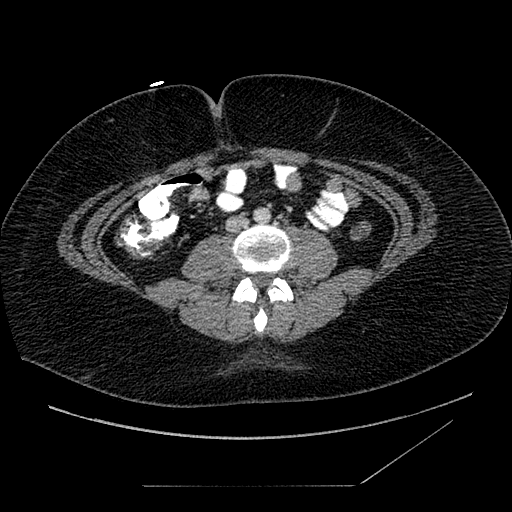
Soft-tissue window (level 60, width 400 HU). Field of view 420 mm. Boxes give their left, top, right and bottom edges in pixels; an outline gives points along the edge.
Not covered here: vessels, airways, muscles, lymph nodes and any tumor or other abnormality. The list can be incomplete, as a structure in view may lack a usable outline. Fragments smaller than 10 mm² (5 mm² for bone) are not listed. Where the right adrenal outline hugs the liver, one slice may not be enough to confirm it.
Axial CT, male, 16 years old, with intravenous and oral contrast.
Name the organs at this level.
Small intestine and large intestine.
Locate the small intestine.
Outline (205, 167) (211, 167) (214, 171) (213, 180) (204, 185) (206, 189) (205, 196) (196, 199) (192, 198) (185, 186) (179, 186) (171, 194) (168, 210) (164, 215) (149, 218) (139, 210) (137, 204) (140, 198) (158, 182) (188, 170); outline (254, 163) (255, 167) (248, 170) (245, 174) (245, 184) (240, 193) (240, 196) (243, 200) (241, 205) (232, 213) (227, 213) (219, 209) (216, 205) (215, 200) (224, 185) (227, 171) (233, 167); outline (274, 161) (296, 162) (300, 165) (297, 171) (302, 185) (302, 188) (300, 190) (288, 192) (276, 186) (276, 170) (272, 166) (272, 163); outline (333, 177) (339, 177) (349, 181) (359, 191) (362, 198) (360, 203) (355, 208) (349, 210) (337, 225) (328, 232) (325, 232) (313, 225) (307, 219) (306, 214) (314, 205) (316, 197) (325, 181).
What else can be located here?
Large intestine: outline (132, 214) (140, 215) (147, 223) (161, 220) (171, 214) (177, 214) (180, 217) (180, 223) (175, 232) (161, 243) (158, 251) (154, 255) (140, 260) (127, 254) (120, 247) (117, 240) (118, 230) (122, 222); outline (361, 220) (366, 220) (368, 222) (370, 232) (365, 239) (359, 242) (355, 242) (350, 237) (349, 231) (353, 224)
Skeleton: outline (258, 225) (274, 226) (285, 234) (287, 241) (279, 237) (271, 238) (265, 235) (251, 245) (240, 245) (235, 251) (233, 249) (233, 246) (238, 236) (245, 230); outline (247, 278) (250, 280) (252, 287) (256, 292) (255, 299) (253, 301) (237, 301) (233, 296) (234, 292) (240, 282); outline (285, 252) (287, 253) (286, 260) (275, 271) (251, 272) (246, 270) (242, 266) (241, 260) (243, 258) (249, 258) (256, 262) (262, 263) (267, 262) (271, 259) (277, 259); outline (260, 311) (262, 311) (265, 314) (267, 320) (264, 327) (261, 330) (258, 330) (254, 324) (254, 319); outline (277, 278) (283, 280) (288, 285) (292, 294) (292, 297) (290, 299) (283, 301) (278, 299) (272, 300) (270, 298) (268, 292) (274, 286) (274, 281)
Outer skin contour: outline (255, 74) (311, 76) (371, 94) (428, 128) (470, 166) (491, 193) (510, 228) (510, 290) (503, 315) (495, 328) (460, 357) (418, 377) (363, 395) (312, 403) (265, 405) (253, 402) (213, 409) (150, 407) (97, 393) (27, 362) (16, 344) (2, 296) (1, 223) (44, 155) (78, 122) (131, 94) (157, 86) (185, 84) (217, 96) (232, 81)